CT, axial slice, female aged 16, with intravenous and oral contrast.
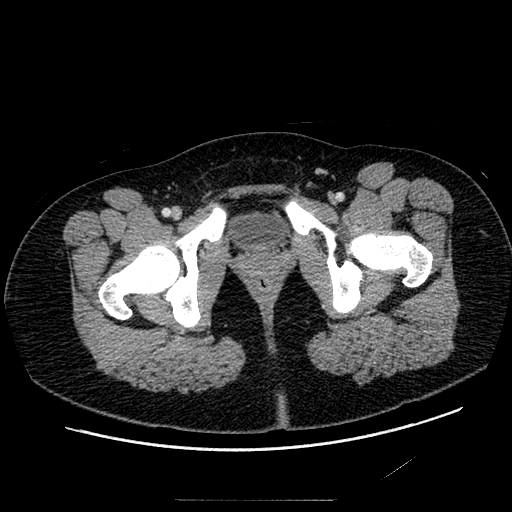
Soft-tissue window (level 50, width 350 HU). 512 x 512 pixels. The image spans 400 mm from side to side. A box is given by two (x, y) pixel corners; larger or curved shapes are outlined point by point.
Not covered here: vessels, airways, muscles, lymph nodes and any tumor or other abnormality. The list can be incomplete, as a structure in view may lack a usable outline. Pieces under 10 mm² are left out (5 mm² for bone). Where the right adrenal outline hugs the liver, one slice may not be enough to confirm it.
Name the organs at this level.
Right proximal femur, urinary bladder, rectum and left proximal femur.
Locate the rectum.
At (253, 273)-(273, 294).
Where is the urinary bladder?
At (228, 214)-(288, 248).
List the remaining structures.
- Right proximal femur: outline (152, 246) (166, 248) (175, 256) (179, 265) (176, 278) (158, 291) (124, 293) (122, 300) (131, 310) (131, 315) (127, 319) (114, 317) (100, 301) (98, 292) (101, 286) (108, 278) (119, 273) (130, 264) (143, 250)
- Left proximal femur: outline (367, 234) (409, 236) (424, 247) (431, 254) (432, 261) (429, 272) (423, 282) (414, 287) (405, 285) (402, 280) (408, 271) (404, 266) (372, 268) (361, 262) (352, 252) (351, 243)
- Other bones: outline (216, 207) (224, 213) (223, 228) (217, 240) (213, 242) (207, 238) (202, 238) (197, 245) (195, 251) (198, 269) (196, 294) (200, 318) (193, 326) (188, 327) (175, 319) (171, 302) (166, 299) (170, 285) (187, 274) (187, 267) (182, 254) (183, 250) (176, 243) (205, 220); outline (293, 201) (301, 208) (309, 212) (325, 228) (334, 234) (333, 241) (335, 244) (331, 251) (328, 246) (326, 235) (322, 229) (313, 226) (309, 229) (306, 234) (301, 234) (296, 231) (287, 212) (287, 207); (327, 256)-(361, 312)
- Outer skin contour: outline (248, 132) (296, 132) (338, 146) (376, 144) (418, 150) (456, 166) (480, 186) (510, 236) (511, 272) (509, 296) (499, 332) (485, 366) (478, 373) (435, 395) (357, 423) (316, 431) (272, 431) (239, 436) (199, 435) (119, 421) (73, 405) (37, 385) (14, 338) (4, 302) (4, 288) (16, 251) (40, 214) (67, 192) (102, 176) (155, 164) (215, 138)